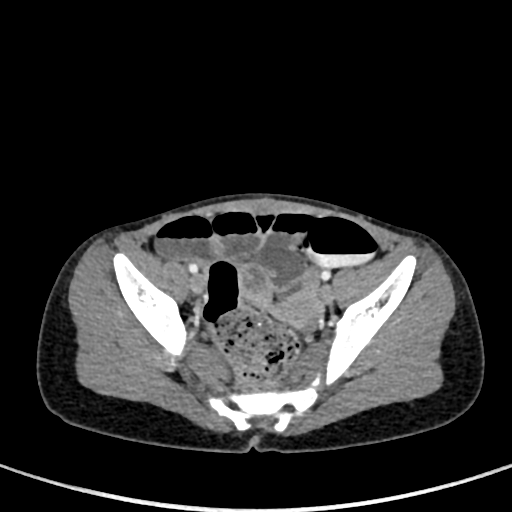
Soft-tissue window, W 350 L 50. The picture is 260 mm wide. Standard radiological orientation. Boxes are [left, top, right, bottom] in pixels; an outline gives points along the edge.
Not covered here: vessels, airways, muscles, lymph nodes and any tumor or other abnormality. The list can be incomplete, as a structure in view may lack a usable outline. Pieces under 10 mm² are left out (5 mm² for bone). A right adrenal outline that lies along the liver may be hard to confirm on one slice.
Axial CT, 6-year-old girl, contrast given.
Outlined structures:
Small intestine: outline 223,211 338,214 367,228 377,239 378,248 365,263 320,271 318,294 323,311 311,331 302,331 243,299 240,268 233,260 217,257 203,267 164,257 156,251 154,235 169,220 190,214 211,216; 38.7 cm²
Rectum: outline 217,259 228,260 237,267 239,295 246,305 287,326 300,340 300,351 278,386 239,385 227,360 214,345 201,317 201,309 206,299 206,272 210,263; 18.6 cm²
Bones: outline 118,254 125,256 149,282 175,302 185,330 185,341 179,353 173,354 168,351 146,329 128,305 120,289 114,268 114,258; outline 309,388 312,388 316,395 313,402 304,410 299,411 292,403 288,402 274,413 256,413 250,415 246,419 247,426 244,429 238,428 231,419 220,414 211,404 211,401 215,399 219,400 231,410 239,411 240,407 234,400 235,396 264,393 282,394; [276, 414, 289, 430]; outline 408,256 414,258 415,266 403,297 345,370 333,381 328,382 326,377 330,352 336,337 337,325 345,311 382,284
Skin surface: outline 244,193 308,198 408,228 434,240 450,256 465,279 479,321 484,374 479,393 471,406 457,419 431,431 384,443 314,453 234,454 171,449 87,431 52,413 38,387 37,340 48,296 70,255 84,241 106,228 174,211 209,198